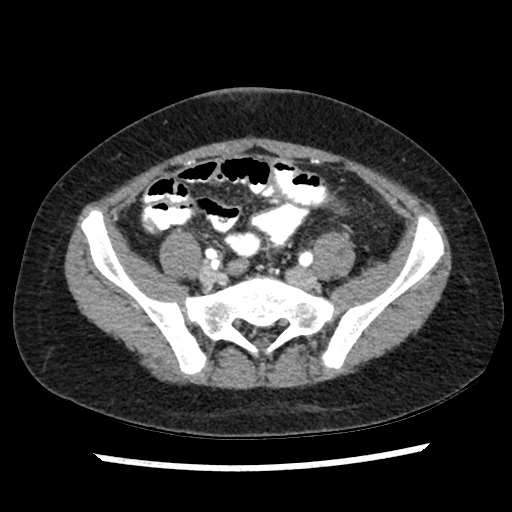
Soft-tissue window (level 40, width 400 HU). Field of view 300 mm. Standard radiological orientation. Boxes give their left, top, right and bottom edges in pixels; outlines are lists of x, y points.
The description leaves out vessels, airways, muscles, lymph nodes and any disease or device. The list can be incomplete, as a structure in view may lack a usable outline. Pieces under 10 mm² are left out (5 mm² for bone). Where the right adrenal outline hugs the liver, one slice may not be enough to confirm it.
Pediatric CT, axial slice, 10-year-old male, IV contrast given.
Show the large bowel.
Outline (286, 201) (291, 201) (300, 207) (309, 208) (310, 210) (298, 230) (281, 248) (277, 249) (273, 247) (262, 234) (251, 228) (247, 224) (247, 220) (254, 212) (279, 205).
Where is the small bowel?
Outline (244, 153) (285, 158) (304, 171) (321, 175) (331, 190) (329, 203) (321, 209) (299, 205) (290, 199) (266, 203) (240, 183) (190, 183) (187, 186) (193, 197) (206, 195) (228, 205) (241, 205) (243, 210) (233, 229) (236, 232) (254, 231) (261, 237) (261, 251) (249, 260) (250, 270) (239, 277) (230, 276) (225, 268) (237, 253) (223, 242) (224, 236) (200, 213) (188, 223) (172, 225) (156, 235) (149, 235) (142, 229) (140, 195) (152, 180) (195, 162).
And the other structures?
Bone: outline (93, 210) (101, 213) (112, 249) (133, 284) (150, 299) (177, 304) (186, 329) (205, 356) (205, 362) (199, 371) (194, 373) (182, 371) (172, 346) (138, 301) (97, 268) (88, 239) (81, 226); outline (257, 278) (275, 280) (325, 300) (333, 307) (331, 317) (316, 331) (291, 337) (270, 351) (268, 348) (271, 344) (290, 325) (286, 318) (278, 318) (268, 325) (256, 325) (241, 317) (234, 318) (232, 327) (255, 347) (254, 352) (228, 339) (211, 338) (197, 322) (188, 317) (187, 298) (214, 294); outline (420, 217) (429, 220) (437, 230) (443, 244) (443, 252) (421, 278) (389, 302) (361, 331) (338, 368) (327, 366) (323, 355) (344, 314) (349, 309) (370, 302) (381, 295) (401, 273) (410, 254)
Body surface (skin): outline (242, 86) (312, 92) (363, 110) (417, 143) (463, 189) (487, 237) (503, 300) (501, 325) (489, 358) (480, 374) (465, 389) (437, 405) (391, 423) (356, 431) (278, 439) (208, 439) (143, 429) (102, 417) (55, 396) (30, 372) (16, 343) (12, 312) (26, 240) (48, 192) (83, 156) (136, 120) (197, 94)